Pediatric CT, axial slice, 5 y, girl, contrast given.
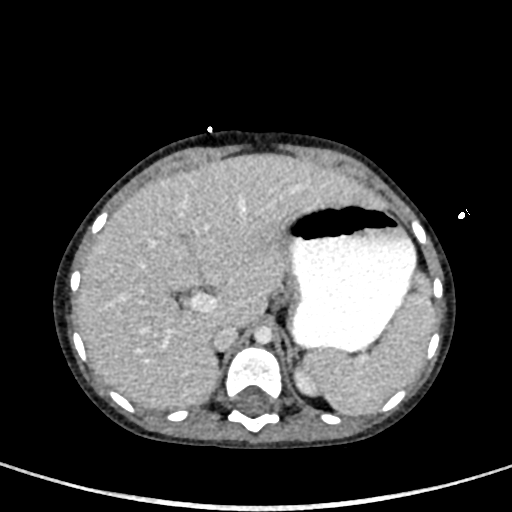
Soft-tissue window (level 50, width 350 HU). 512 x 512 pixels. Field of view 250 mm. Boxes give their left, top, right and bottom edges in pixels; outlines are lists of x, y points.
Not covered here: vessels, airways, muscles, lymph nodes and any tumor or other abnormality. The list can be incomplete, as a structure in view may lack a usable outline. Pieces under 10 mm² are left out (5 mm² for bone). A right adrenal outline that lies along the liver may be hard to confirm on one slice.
On this slice:
The liver is at outline (258, 153) (280, 154) (337, 172) (378, 195) (387, 207) (361, 201) (330, 200) (304, 208) (285, 220) (282, 224) (284, 276) (268, 295) (259, 316) (241, 326) (223, 327) (211, 338) (210, 347) (219, 371) (208, 398) (198, 405) (181, 409) (153, 409) (140, 405) (100, 374) (84, 344) (79, 304) (90, 254) (117, 211) (148, 184) (187, 168). Spinal canal at left=236, top=385, right=270, bottom=416. Left adrenal gland: outline (280, 330) (287, 335) (292, 348) (299, 357) (298, 359) (294, 355) (292, 356) (290, 367) (288, 366) (287, 344). The stomach is at outline (334, 202) (364, 204) (388, 212) (402, 226) (415, 251) (415, 267) (403, 299) (378, 337) (364, 349) (353, 352) (334, 346) (301, 347) (293, 341) (287, 326) (289, 294) (284, 227) (306, 210). Left kidney: outline (299, 361) (301, 362) (302, 367) (307, 376) (319, 389) (318, 395) (308, 396) (298, 389) (294, 381) (293, 371). Spleen at outline (415, 270) (424, 273) (430, 282) (434, 311) (433, 326) (419, 365) (411, 377) (376, 408) (353, 414) (337, 411) (308, 375) (302, 362) (304, 355) (315, 349) (331, 348) (351, 357) (370, 354) (410, 290). The skeleton is at left=71, top=273, right=79, bottom=288; left=74, top=335, right=84, bottom=357; left=92, top=215, right=105, bottom=231; left=112, top=393, right=131, bottom=410; left=170, top=411, right=185, bottom=421; left=227, top=348, right=280, bottom=396; outline (234, 411) (237, 411) (249, 418) (257, 418) (265, 414) (275, 415) (277, 417) (277, 420) (274, 422) (268, 422) (259, 429) (253, 431) (247, 428) (242, 423) (238, 421) (232, 421) (229, 418) (231, 413); left=323, top=414, right=338, bottom=423; left=384, top=392, right=403, bottom=409; left=413, top=223, right=425, bottom=241; left=428, top=336, right=437, bottom=355; left=434, top=280, right=441, bottom=296. Outer skin contour: outline (214, 130) (294, 132) (349, 146) (371, 159) (403, 190) (435, 233) (453, 279) (455, 319) (451, 341) (441, 368) (426, 393) (408, 413) (378, 434) (357, 440) (354, 444) (343, 442) (285, 448) (155, 441) (134, 434) (110, 419) (91, 401) (74, 377) (58, 340) (53, 309) (56, 274) (70, 240) (96, 202) (134, 165) (167, 144).